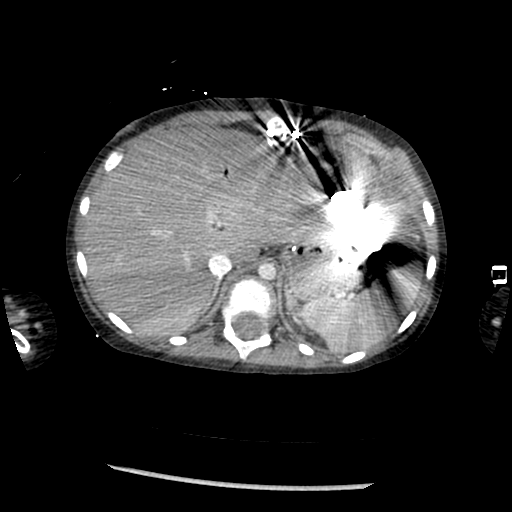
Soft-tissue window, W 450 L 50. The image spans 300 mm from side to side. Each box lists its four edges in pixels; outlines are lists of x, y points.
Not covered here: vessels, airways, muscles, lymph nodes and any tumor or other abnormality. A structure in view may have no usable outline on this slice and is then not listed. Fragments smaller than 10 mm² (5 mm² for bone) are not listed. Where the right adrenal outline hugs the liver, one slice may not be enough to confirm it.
CT, axial slice, 6-year-old female, with intravenous and oral contrast.
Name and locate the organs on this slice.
| Structure | Location |
|---|---|
| Liver | outline (180, 126) (232, 128) (260, 138) (280, 158) (308, 176) (324, 194) (347, 252) (308, 239) (266, 246) (217, 280) (210, 299) (185, 330) (167, 337) (144, 337) (94, 295) (80, 232) (97, 185) (130, 146) (149, 134) |
| Spinal canal | left=234, top=312, right=263, bottom=336 |
| Stomach | outline (288, 244) (320, 245) (352, 261) (358, 266) (361, 273) (357, 286) (352, 290) (341, 289) (309, 300) (298, 299) (292, 291) (290, 268) (282, 254) |
| Spleen | outline (416, 258) (424, 263) (417, 296) (399, 325) (378, 342) (353, 352) (332, 351) (324, 339) (303, 321) (300, 311) (305, 303) (328, 296) (349, 300) (383, 273) |
| Bones | left=13, top=330, right=29, bottom=353; left=77, top=252, right=87, bottom=275; left=80, top=197, right=89, bottom=214; left=105, top=152, right=121, bottom=171; left=108, top=312, right=131, bottom=333; left=170, top=336, right=186, bottom=345; outline (250, 279) (265, 286) (269, 294) (271, 301) (267, 316) (263, 317) (251, 310) (241, 311) (232, 317) (230, 325) (236, 336) (242, 341) (245, 342) (258, 339) (264, 333) (268, 334) (270, 341) (265, 346) (253, 349) (245, 358) (243, 358) (240, 357) (235, 346) (224, 335) (225, 318) (223, 310) (229, 305) (230, 298) (237, 290) (240, 282); left=299, top=343, right=313, bottom=355; left=343, top=351, right=364, bottom=363; left=398, top=311, right=415, bottom=331; left=423, top=202, right=433, bottom=223; left=426, top=256, right=435, bottom=278 |
| Skin surface | outline (12, 290) (25, 290) (38, 296) (49, 307) (53, 315) (57, 332) (55, 344) (49, 356) (37, 365) (31, 365) (23, 359) (14, 340) (4, 305) (5, 296); outline (256, 97) (333, 108) (364, 116) (400, 136) (423, 163) (437, 195) (445, 227) (445, 280) (429, 322) (398, 355) (347, 373) (271, 375) (218, 371) (117, 349) (107, 343) (86, 318) (68, 272) (66, 228) (76, 191) (98, 153) (119, 130) (155, 110) (204, 98); left=480, top=288, right=507, bottom=352 |